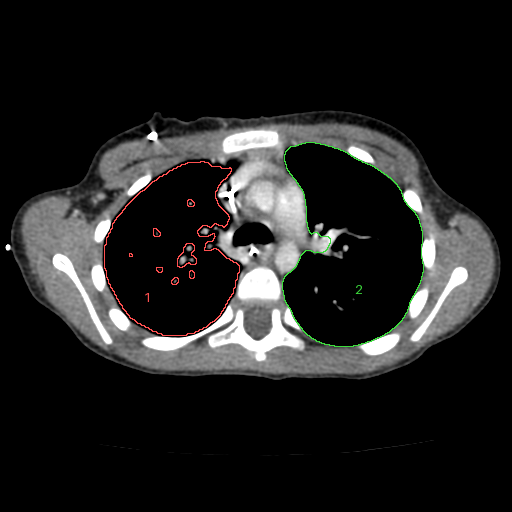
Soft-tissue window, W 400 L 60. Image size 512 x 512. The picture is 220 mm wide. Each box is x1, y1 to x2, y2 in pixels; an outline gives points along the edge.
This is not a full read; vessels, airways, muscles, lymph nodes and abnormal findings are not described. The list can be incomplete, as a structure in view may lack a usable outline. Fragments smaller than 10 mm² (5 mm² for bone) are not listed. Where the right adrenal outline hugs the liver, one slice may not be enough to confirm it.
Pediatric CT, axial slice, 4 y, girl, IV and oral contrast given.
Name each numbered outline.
1: right lung
2: left lung
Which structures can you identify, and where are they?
- Spinal canal: x1=243 y1=304 x2=270 y2=337
- Right lung: outline [200, 161, 231, 168, 215, 192, 218, 204, 229, 216, 227, 224, 224, 227, 215, 223, 211, 227, 203, 225, 197, 232, 200, 236, 214, 233, 213, 240, 208, 241, 204, 249, 218, 249, 239, 265, 239, 272, 233, 293, 214, 321, 194, 333, 162, 335, 137, 323, 122, 308, 106, 277, 104, 245, 116, 217, 140, 191, 169, 170, 187, 162] with a hole [187, 243, 194, 246, 191, 254, 196, 262, 180, 267, 177, 259]; 30.5 cm²
- Left lung: outline [305, 142, 338, 148, 386, 174, 397, 184, 421, 226, 423, 272, 407, 312, 389, 332, 358, 345, 334, 346, 311, 338, 296, 322, 284, 300, 283, 278, 296, 265, 300, 255, 305, 250, 322, 252, 330, 242, 327, 236, 309, 232, 303, 192, 284, 161, 285, 151, 290, 146]; 38.8 cm²
- Thymus: x1=245 y1=149 x2=282 y2=160
- Esophagus: x1=243 y1=245 x2=269 y2=264
- Bones: outline [57, 253, 64, 255, 71, 262, 76, 275, 93, 306, 98, 319, 111, 340, 110, 343, 106, 343, 102, 338, 91, 318, 84, 299, 74, 282, 65, 272, 59, 270, 54, 266, 52, 260]; x1=91 y1=264 x2=105 y2=290; x1=94 y1=219 x2=110 y2=242; x1=109 y1=308 x2=129 y2=330; x1=127 y1=174 x2=150 y2=195; outline [228, 306, 231, 308, 233, 314, 229, 321, 204, 333, 180, 347, 172, 350, 159, 350, 149, 347, 143, 343, 144, 340, 151, 337, 181, 338, 197, 334, 215, 323, 222, 316]; outline [275, 309, 280, 313, 280, 321, 283, 328, 300, 341, 301, 343, 299, 347, 277, 345, 264, 353, 264, 359, 258, 360, 255, 357, 254, 351, 247, 349, 239, 343, 230, 342, 214, 347, 210, 345, 209, 338, 229, 327, 233, 323, 236, 313, 239, 310, 243, 315, 242, 325, 244, 331, 252, 339, 256, 341, 261, 340, 272, 328, 272, 312]; x1=223 y1=130 x2=278 y2=153; x1=238 y1=268 x2=279 y2=299; x1=284 y1=309 x2=298 y2=328; x1=348 y1=146 x2=373 y2=162; x1=361 y1=334 x2=399 y2=354; x1=404 y1=190 x2=421 y2=211; x1=410 y1=289 x2=427 y2=317; outline [457, 267, 462, 267, 466, 270, 466, 279, 462, 283, 455, 286, 445, 297, 420, 338, 415, 341, 412, 340, 412, 335, 434, 308, 449, 281, 452, 272]; x1=422 y1=238 x2=435 y2=268
- Skin surface: outline [322, 110, 366, 115, 399, 130, 418, 149, 439, 184, 473, 211, 495, 239, 500, 268, 488, 302, 462, 329, 413, 361, 366, 378, 272, 379, 242, 375, 149, 373, 111, 361, 88, 348, 36, 299, 26, 285, 10, 248, 10, 234, 17, 213, 34, 196, 78, 179, 98, 150, 117, 134, 158, 116, 255, 117]